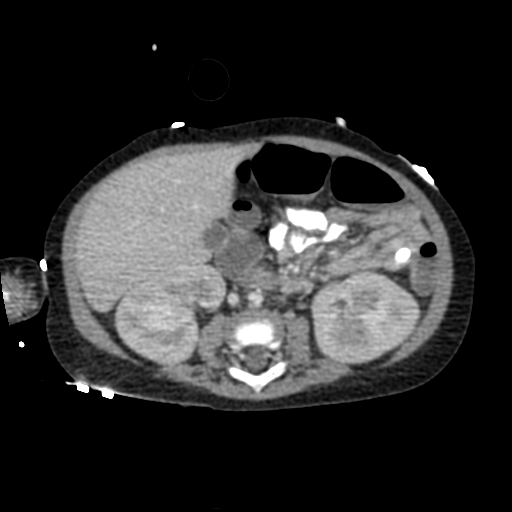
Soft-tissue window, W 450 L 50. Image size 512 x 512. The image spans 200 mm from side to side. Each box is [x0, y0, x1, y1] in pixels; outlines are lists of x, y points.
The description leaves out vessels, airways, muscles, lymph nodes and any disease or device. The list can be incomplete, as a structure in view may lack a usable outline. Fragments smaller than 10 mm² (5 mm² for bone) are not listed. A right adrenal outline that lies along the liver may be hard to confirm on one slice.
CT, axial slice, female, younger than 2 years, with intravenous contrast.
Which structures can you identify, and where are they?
Liver: outline 251,142 259,143 233,165 231,190 224,213 199,230 199,242 211,254 210,260 176,262 150,271 132,282 108,312 95,311 84,296 75,259 78,224 92,193 122,168 145,158; area 25.7 cm². Right kidney at outline 183,263 213,266 225,280 226,293 215,310 195,305 197,340 191,357 180,363 160,365 133,350 120,338 114,324 114,313 120,298 135,283 154,272; area 11.9 cm². The gallbladder is at [200, 223, 226, 252]. The large bowel is at outline 234,196 243,196 254,200 260,204 262,210 261,223 255,232 262,239 265,251 257,260 254,271 244,286 224,276 213,261 214,256 228,239 228,229 223,216; outline 266,140 369,160 390,173 411,200 399,207 359,210 334,200 323,190 302,203 264,195 248,185 239,185 234,177 235,164; [408, 240, 439, 298]; area 18.9 cm². The small bowel is at outline 411,202 423,218 430,236 417,245 405,270 355,271 324,283 300,299 249,284 260,259 268,250 266,221 277,207 287,204 325,210 339,206 375,212 401,208; area 17.6 cm². The left kidney is at outline 363,271 383,274 413,296 419,304 419,319 409,337 397,347 367,361 336,361 318,348 310,302 313,295 330,282 342,281 350,274; area 11.7 cm². Bone at [229, 362, 284, 390]; [235, 321, 278, 347]. The body surface (skin) is at outline 277,117 332,120 352,128 382,149 422,169 459,218 474,258 472,309 457,351 431,379 407,391 384,397 267,411 216,410 103,394 85,389 69,377 37,323 17,318 1,306 4,301 0,282 1,260 34,252 42,243 50,221 67,193 108,155 135,138 165,126 214,126.